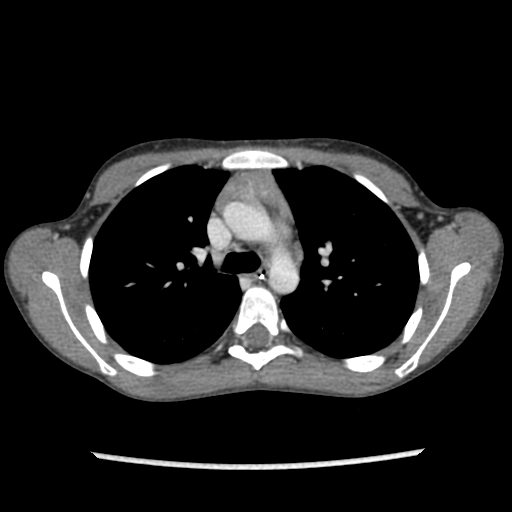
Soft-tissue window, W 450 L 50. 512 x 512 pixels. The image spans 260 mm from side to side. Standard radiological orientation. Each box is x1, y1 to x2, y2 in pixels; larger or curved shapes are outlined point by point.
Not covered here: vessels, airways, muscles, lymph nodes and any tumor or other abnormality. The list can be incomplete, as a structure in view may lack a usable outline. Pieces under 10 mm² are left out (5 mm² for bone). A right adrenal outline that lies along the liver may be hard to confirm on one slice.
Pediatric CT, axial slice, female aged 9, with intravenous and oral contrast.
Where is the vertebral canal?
At x1=244 y1=323 x2=269 y2=348.
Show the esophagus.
At x1=251 y1=265 x2=268 y2=285.
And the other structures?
Right lung: outline [187, 165, 228, 174, 205, 225, 207, 243, 202, 247, 195, 245, 190, 250, 197, 263, 201, 266, 209, 259, 219, 271, 229, 253, 252, 252, 259, 259, 259, 264, 253, 271, 236, 274, 241, 298, 233, 317, 215, 341, 182, 361, 156, 363, 133, 355, 106, 330, 92, 298, 90, 260, 100, 228, 124, 197, 147, 180]
Thymus: outline [254, 170, 267, 170, 271, 174, 281, 193, 280, 200, 273, 201, 256, 194, 240, 193, 230, 196, 221, 208, 217, 210, 214, 207, 215, 202, 229, 179, 234, 174]
Left lung: outline [313, 165, 327, 166, 349, 176, 385, 203, 405, 228, 417, 254, 419, 283, 411, 314, 391, 343, 366, 355, 336, 358, 314, 349, 293, 333, 280, 308, 282, 297, 298, 285, 304, 252, 292, 212, 274, 171, 291, 167, 300, 170] with a hole [326, 245, 331, 251, 329, 263, 324, 266, 317, 250]
Bone: outline [45, 271, 51, 272, 57, 276, 60, 284, 63, 302, 71, 322, 97, 355, 115, 370, 115, 373, 113, 375, 102, 371, 97, 360, 73, 332, 64, 316, 56, 293, 42, 279, 42, 274]; x1=80 y1=238 x2=92 y2=276; x1=86 y1=306 x2=105 y2=342; x1=115 y1=354 x2=153 y2=376; outline [165, 165, 167, 167, 164, 170, 136, 184, 137, 181, 150, 170]; x1=223 y1=151 x2=286 y2=167; outline [235, 345, 241, 346, 249, 354, 266, 352, 273, 347, 279, 345, 282, 345, 294, 352, 286, 352, 279, 354, 263, 364, 258, 369, 256, 369, 250, 363, 232, 355, 228, 351, 231, 347]; x1=235 y1=289 x2=277 y2=335; x1=346 y1=356 x2=383 y2=372; outline [357, 175, 364, 177, 379, 189, 384, 195, 386, 201, 360, 182, 356, 178]; outline [464, 262, 467, 262, 470, 265, 470, 269, 456, 282, 451, 293, 451, 300, 446, 314, 421, 351, 415, 367, 406, 373, 405, 372, 413, 365, 412, 362, 410, 363, 402, 370, 402, 375, 399, 376, 395, 371, 401, 367, 418, 350, 426, 340, 439, 319, 450, 290, 451, 272, 457, 265]; x1=403 y1=308 x2=421 y2=342; x1=418 y1=252 x2=429 y2=283
Body surface (skin): outline [302, 137, 336, 138, 369, 146, 398, 163, 436, 202, 477, 210, 496, 226, 501, 236, 503, 259, 493, 296, 466, 338, 436, 365, 398, 387, 368, 397, 247, 391, 179, 402, 147, 402, 122, 395, 68, 365, 50, 352, 31, 331, 1, 276, 1, 259, 20, 233, 70, 213, 95, 174, 111, 157, 131, 146, 167, 138, 243, 140]